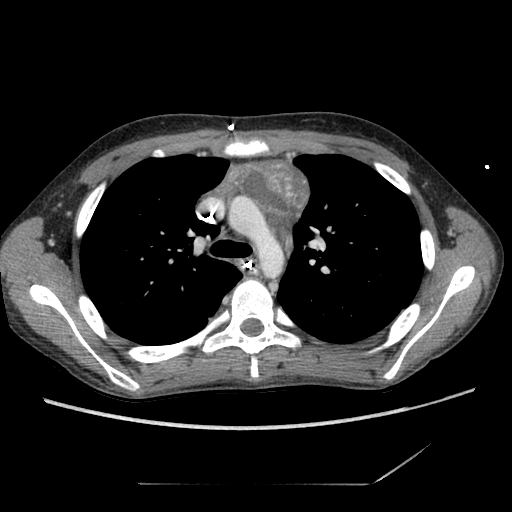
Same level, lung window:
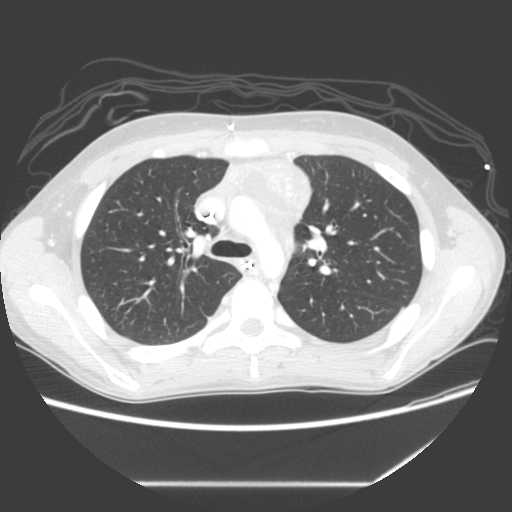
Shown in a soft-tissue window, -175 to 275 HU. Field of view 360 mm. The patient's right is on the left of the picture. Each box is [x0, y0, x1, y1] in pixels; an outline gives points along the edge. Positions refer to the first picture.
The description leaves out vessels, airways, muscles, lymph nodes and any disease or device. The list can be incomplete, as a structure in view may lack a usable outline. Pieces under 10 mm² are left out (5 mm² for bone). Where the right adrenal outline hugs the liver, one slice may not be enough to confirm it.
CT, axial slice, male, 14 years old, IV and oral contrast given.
Structures:
- Right lung: outline 184,154 196,158 220,158 228,163 221,180 204,191 193,204 195,216 218,230 199,235 189,227 185,235 192,239 191,255 198,258 204,254 214,262 230,264 241,276 198,331 172,343 147,345 117,333 106,322 84,286 80,248 104,193 117,178 143,160
- Thymus: outline 270,159 283,159 293,164 304,175 309,188 308,198 299,216 289,222 287,228 280,218 261,208 248,194 234,192 222,195 215,191 233,165
- Esophagus: outline 250,256 255,257 259,262 259,269 255,275 245,275 242,273 239,267 240,260 242,258
- Spinal canal: outline 250,318 257,319 261,323 262,330 259,333 246,334 243,331 241,327 242,323
- Left lung: outline 325,154 346,156 375,171 407,197 419,223 422,269 415,294 380,329 348,343 325,341 309,333 294,322 278,300 280,281 296,250 294,227 312,195 310,180 295,160 304,155 with a hole 329,224 336,231 334,234 325,231 with a hole 309,225 317,227 326,240 328,247 323,254 307,248 301,251 305,240 311,237 with a hole 310,257 318,261 314,266 307,262 with a hole 324,262 332,270 330,274 319,271
- Bones: outline 35,284 46,287 56,296 72,319 80,335 93,352 109,366 126,375 134,381 138,385 138,387 135,389 131,389 130,388 133,386 127,380 113,372 112,375 127,387 114,382 105,368 80,342 68,321 54,307 38,303 32,298 29,289; outline 101,185 103,185 103,190 97,204 84,230 80,235 78,235 76,227 79,213 88,197; outline 82,296 86,297 96,309 103,324 103,330 105,334 104,338 97,334 90,327 80,311 79,300; outline 226,311 229,314 229,317 213,327 205,335 200,343 195,345 187,345 181,353 173,357 157,362 141,362 133,358 129,353 133,348 141,346 166,346 183,342 200,333; [155, 150, 163, 155]; outline 248,280 260,283 269,293 274,325 284,332 292,334 299,342 293,347 270,344 253,353 248,353 236,345 224,346 209,352 204,351 205,341 222,332 229,325 232,317 231,304 234,292 239,285 with a hole 248,317 256,317 262,322 264,330 258,336 249,337 241,332 240,324; outline 254,140 257,140 260,143 263,142 267,146 267,149 247,155 229,154 225,151 227,146 235,142 247,144; [250, 357, 257, 377]; [277, 309, 292, 325]; outline 377,163 391,168 400,175 407,183 409,187 409,192 408,193 403,191 384,177 377,169 375,165; outline 462,266 471,266 474,269 474,276 470,284 466,288 454,293 449,297 435,321 408,348 395,374 390,378 385,377 384,376 397,361 408,342 435,315 442,302 452,276; outline 413,304 416,304 419,307 419,313 413,325 397,341 385,346 384,344 389,338 391,327 394,322 407,308; outline 426,230 431,235 434,244 434,262 431,268 429,268 424,263 422,256 421,233
- Skin surface: outline 290,112 347,114 389,130 416,150 493,229 503,252 499,282 484,314 457,345 409,380 380,391 294,385 270,389 197,390 129,401 98,393 83,385 15,332 1,295 1,233 93,142 124,124 156,115 258,116